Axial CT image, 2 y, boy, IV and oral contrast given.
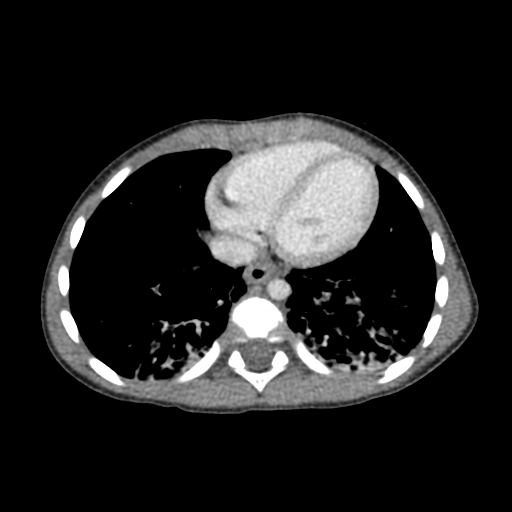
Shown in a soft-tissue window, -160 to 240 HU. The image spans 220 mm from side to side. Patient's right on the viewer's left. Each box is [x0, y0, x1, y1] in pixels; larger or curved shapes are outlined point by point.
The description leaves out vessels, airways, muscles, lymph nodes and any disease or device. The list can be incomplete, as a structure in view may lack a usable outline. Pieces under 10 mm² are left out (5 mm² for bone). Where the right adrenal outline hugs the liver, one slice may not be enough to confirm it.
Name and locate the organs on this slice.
- Vertebral canal: [242, 340, 273, 368]
- Right lung: outline 206,149 223,150 230,156 205,187 203,210 206,224 196,232 215,260 241,270 245,291 230,303 225,327 209,345 196,347 187,343 185,353 180,357 174,358 168,353 143,377 137,371 127,377 98,358 78,329 70,307 70,268 74,252 98,206 129,176 166,154 with a hole 195,317 202,321 199,335 191,323 172,331 161,329 164,321 173,323
- Left lung: outline 379,169 394,178 405,191 429,236 435,270 431,311 419,339 409,345 398,329 388,329 374,315 369,317 362,309 361,297 352,289 343,297 343,303 355,314 351,330 347,331 340,325 334,325 331,330 359,347 355,351 346,347 326,355 323,351 328,347 331,336 329,333 319,337 314,335 306,311 299,317 305,323 303,330 296,331 290,326 292,309 287,303 293,289 287,277 293,271 304,273 329,264 357,247 378,210 with a hole 323,289 331,290 333,296 328,303 315,307 311,297 318,296
- Heart: outline 302,141 337,144 370,163 377,183 377,200 363,233 338,254 302,266 275,268 259,260 240,264 217,257 205,235 209,219 206,198 215,176 242,155
- Esophagus: [244, 263, 272, 285]
- Bone: [58, 266, 68, 294]; [60, 311, 78, 341]; [70, 217, 84, 247]; [90, 358, 121, 384]; [102, 168, 129, 196]; outline 215,342 219,347 219,351 216,358 209,367 195,377 187,380 180,380 180,378 186,372 205,356 212,348; outline 235,351 239,353 243,360 243,368 246,371 255,374 261,374 270,371 273,367 272,361 274,356 279,351 281,351 286,356 287,362 283,366 283,369 269,379 261,390 259,390 251,382 238,373 234,367 229,364 229,359 233,352; [232, 297, 282, 337]; [270, 336, 278, 341]; [297, 342, 329, 373]; [380, 357, 413, 382]; [398, 174, 423, 207]; [423, 315, 441, 346]; [432, 232, 444, 263]; [435, 277, 448, 306]
- Body surface (skin): outline 285,113 320,114 353,124 392,147 414,170 445,218 473,284 477,314 465,340 433,370 398,391 354,405 325,409 200,413 111,397 71,375 47,344 42,328 41,297 46,269 58,236 89,185 122,154 172,126 201,119 250,119